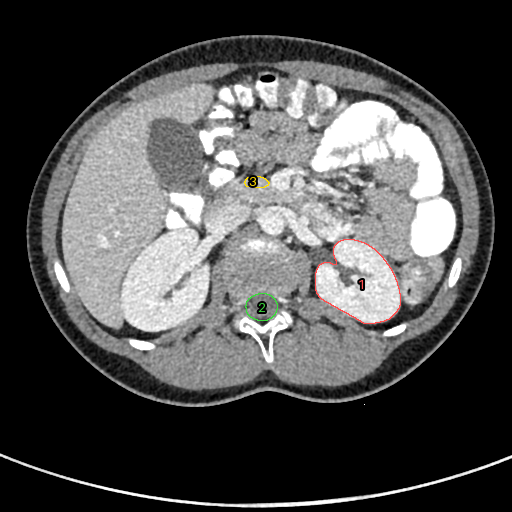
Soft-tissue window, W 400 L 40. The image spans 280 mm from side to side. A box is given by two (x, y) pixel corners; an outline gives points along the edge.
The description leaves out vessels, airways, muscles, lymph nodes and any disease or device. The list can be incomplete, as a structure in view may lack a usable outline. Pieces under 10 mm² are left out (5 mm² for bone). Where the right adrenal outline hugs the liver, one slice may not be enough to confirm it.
Transverse CT slice, 13-year-old boy, contrast given.
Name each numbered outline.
1: left kidney
2: spinal canal
3: pancreas
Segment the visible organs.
Liver: outline (195, 84) (205, 84) (213, 89) (211, 101) (198, 120) (192, 122) (163, 112) (149, 118) (144, 126) (143, 157) (147, 170) (163, 192) (165, 215) (158, 232) (132, 257) (119, 281) (121, 326) (106, 326) (82, 303) (64, 260) (62, 222) (70, 188) (88, 146) (111, 119) (144, 100)
Right kidney: outline (180, 228) (192, 228) (199, 235) (198, 245) (210, 265) (206, 298) (193, 316) (177, 325) (157, 331) (136, 328) (122, 314) (124, 276) (135, 257) (150, 242) (165, 232)
Gallbladder: outline (162, 115) (187, 122) (195, 130) (199, 139) (202, 160) (195, 181) (187, 190) (172, 189) (161, 183) (153, 174) (147, 161) (144, 145) (145, 132) (149, 122)
Large intestine: outline (256, 70) (271, 70) (325, 84) (345, 96) (348, 102) (331, 122) (318, 129) (282, 109) (262, 103) (240, 111) (234, 141) (240, 160) (236, 175) (209, 196) (202, 211) (202, 227) (165, 227) (165, 192) (191, 191) (204, 164) (205, 153) (198, 124) (224, 85); (400, 255)-(446, 305)
Duodenum: outline (234, 180) (239, 181) (246, 188) (274, 188) (283, 191) (302, 191) (306, 192) (308, 197) (300, 209) (280, 203) (246, 202) (235, 200) (230, 200) (221, 204) (211, 203) (215, 194) (222, 187)
Small intestine: outline (364, 99) (385, 102) (397, 111) (403, 121) (413, 122) (426, 132) (443, 166) (445, 185) (441, 195) (456, 212) (455, 233) (443, 252) (411, 257) (396, 270) (377, 247) (363, 239) (342, 236) (331, 243) (326, 241) (300, 213) (314, 194) (344, 214) (358, 216) (373, 174) (368, 167) (346, 166) (313, 172) (298, 165) (282, 163) (248, 166) (237, 147) (238, 134) (249, 124) (248, 115) (254, 110) (285, 112) (296, 122) (317, 132) (331, 125) (351, 103)
Pancreas: (244, 176)-(269, 187)
Spinal canal: (245, 293)-(277, 320)
Left kidney: outline (343, 239) (368, 244) (391, 268) (399, 288) (400, 305) (389, 319) (363, 323) (324, 301) (316, 293) (316, 269) (323, 262) (336, 263) (333, 247)
Bones: (54, 262)-(69, 291); (129, 339)-(154, 349); outline (282, 312) (287, 313) (291, 321) (286, 327) (278, 330) (274, 334) (272, 342) (273, 359) (270, 362) (268, 362) (263, 354) (262, 348) (258, 341) (251, 334) (240, 330) (239, 322) (244, 317) (246, 317) (260, 326) (264, 326) (277, 315) (281, 316) (283, 314); (248, 240)-(264, 250); (384, 324)-(405, 335); (448, 258)-(461, 286)
Skin surface: outline (240, 34) (277, 34) (338, 44) (398, 70) (428, 90) (455, 115) (483, 163) (495, 219) (491, 257) (483, 282) (451, 334) (410, 373) (370, 395) (350, 401) (322, 403) (264, 392) (203, 407) (171, 405) (148, 399) (103, 375) (68, 342) (46, 310) (34, 282) (26, 245) (28, 206) (40, 170) (64, 131) (97, 96) (139, 66) (189, 44)